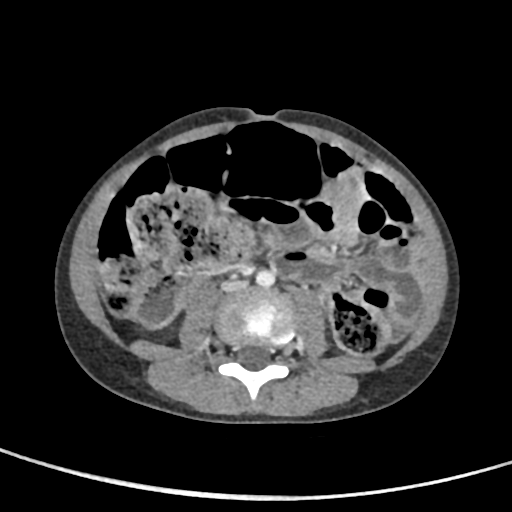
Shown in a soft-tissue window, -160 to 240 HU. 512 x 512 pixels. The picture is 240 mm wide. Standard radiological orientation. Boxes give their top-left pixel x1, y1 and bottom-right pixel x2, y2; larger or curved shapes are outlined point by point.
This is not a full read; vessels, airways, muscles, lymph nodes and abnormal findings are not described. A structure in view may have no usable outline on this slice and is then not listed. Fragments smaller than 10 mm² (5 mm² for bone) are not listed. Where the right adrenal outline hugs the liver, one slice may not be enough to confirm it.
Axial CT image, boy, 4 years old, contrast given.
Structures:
- Small bowel: outline [321, 140, 345, 148, 390, 177, 406, 195, 421, 226, 429, 270, 427, 295, 416, 322, 396, 342, 388, 339, 379, 318, 366, 303, 343, 290, 328, 283, 295, 282, 278, 276, 270, 266, 273, 249, 263, 244, 256, 226, 218, 204, 219, 198, 259, 198, 286, 203, 313, 200, 325, 184]
- Large bowel: outline [260, 119, 283, 123, 314, 139, 323, 172, 320, 191, 304, 201, 215, 194, 214, 202, 221, 210, 236, 215, 251, 228, 255, 245, 250, 257, 221, 267, 187, 270, 165, 267, 155, 261, 162, 270, 179, 274, 189, 282, 190, 294, 186, 305, 168, 324, 157, 328, 147, 328, 113, 315, 102, 299, 95, 274, 96, 237, 110, 199, 117, 192, 122, 193, 127, 177, 150, 156, 236, 124]; outline [324, 284, 336, 288, 370, 309, 386, 337, 386, 344, 381, 352, 374, 356, 361, 357, 350, 354, 337, 345, 332, 333]
- Bone: outline [226, 363, 237, 363, 244, 369, 253, 372, 262, 370, 269, 365, 281, 365, 285, 366, 288, 372, 283, 377, 272, 378, 263, 383, 258, 388, 257, 393, 253, 399, 247, 387, 239, 379, 234, 376, 228, 376, 220, 373, 218, 369, 219, 367, 222, 364]; x1=247 y1=306 x2=275 y2=335; x1=272 y1=332 x2=293 y2=343
- Body surface (skin): outline [209, 108, 237, 108, 262, 119, 296, 110, 336, 118, 388, 150, 431, 196, 455, 247, 459, 299, 453, 330, 442, 356, 430, 374, 409, 394, 377, 411, 325, 423, 211, 423, 165, 413, 121, 397, 96, 382, 76, 361, 62, 335, 54, 295, 58, 249, 70, 217, 92, 184, 118, 158, 167, 124]